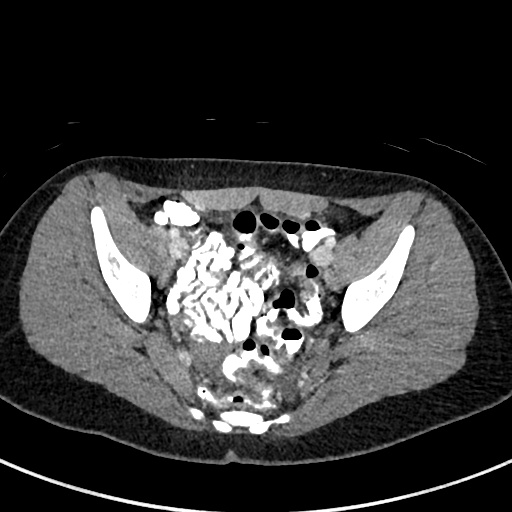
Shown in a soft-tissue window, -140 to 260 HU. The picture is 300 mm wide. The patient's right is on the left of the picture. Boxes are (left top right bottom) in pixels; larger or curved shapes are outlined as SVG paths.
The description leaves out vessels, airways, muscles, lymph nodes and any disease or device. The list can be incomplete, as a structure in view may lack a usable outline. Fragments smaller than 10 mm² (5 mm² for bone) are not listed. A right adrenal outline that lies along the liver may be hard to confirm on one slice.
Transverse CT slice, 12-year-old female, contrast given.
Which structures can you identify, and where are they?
| Structure | Location |
|---|---|
| Small intestine | outline M168 197L187 202L219 231L233 247V265L261 288L264 299L244 339L228 345H203L182 335L169 322L166 296L176 269L190 250V243L181 229L173 225H159L153 220Z; about 31.8 cm² on this slice |
| Large intestine | outline M249 206L293 218H317L336 232L308 251L296 249L279 233L272 235L261 228L258 232L261 244L268 251L285 259L310 260L320 267L323 278V318L305 341L281 401L238 387L222 373L225 358L250 336L254 322L268 299L264 289L240 267L228 235L230 218L239 209Z; about 42.6 cm² on this slice |
| Rectum | outline M202 379H204L212 389L218 392H225L234 389L241 390L255 396L278 401L282 404V406L275 411L267 412L244 409L214 411L202 404L196 394V387Z; about 5.3 cm² on this slice |
| Skeleton | outline M96 206L101 208L110 235L120 253L149 278L150 304L148 314L142 322L134 321L122 309L102 275L90 218L91 211Z; (190 409 202 419); outline M230 411H245L257 414L261 416L262 420L265 422L276 420L283 415H287L289 419L282 423L274 421L267 427L265 431L261 433H253L249 430L248 426L233 425L231 423L229 424L231 427L229 431L224 432L217 429L213 422L215 420L222 422L224 420L220 415L224 412Z; outline M408 225L413 228L414 237L402 275L394 292L364 325L353 332L348 331L341 315L346 290L352 282L369 275L383 262L402 230Z |
| Outer skin contour | outline M99 156L308 162L397 172L434 184L472 217L510 273V399L379 451L324 463L274 467L204 465L157 457L101 437L62 429L1 402V225L54 174L75 162Z |